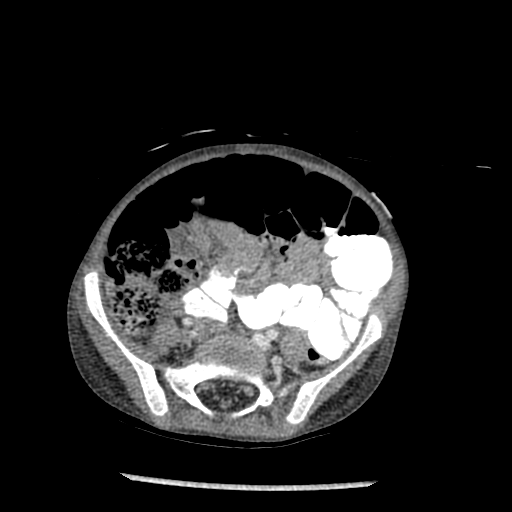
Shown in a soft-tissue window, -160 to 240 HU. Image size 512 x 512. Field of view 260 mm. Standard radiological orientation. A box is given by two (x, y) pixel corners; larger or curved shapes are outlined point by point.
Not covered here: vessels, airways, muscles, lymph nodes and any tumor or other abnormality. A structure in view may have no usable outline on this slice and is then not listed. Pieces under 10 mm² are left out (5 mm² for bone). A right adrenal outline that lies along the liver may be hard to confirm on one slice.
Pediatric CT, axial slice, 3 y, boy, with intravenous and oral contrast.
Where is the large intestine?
Outline (229, 153) (278, 156) (298, 164) (304, 173) (310, 170) (335, 178) (371, 207) (379, 222) (377, 233) (343, 235) (332, 231) (317, 238) (300, 238) (280, 264) (277, 246) (262, 234) (248, 234) (231, 221) (184, 217) (165, 231) (171, 255) (176, 259) (194, 261) (195, 275) (183, 290) (163, 300) (155, 333) (148, 344) (125, 339) (110, 315) (103, 293) (104, 251) (114, 220) (135, 195) (158, 178) (184, 166); (296, 339)-(325, 369).
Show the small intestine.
Outline (212, 222) (235, 226) (250, 238) (263, 238) (274, 248) (275, 262) (279, 266) (288, 261) (301, 241) (321, 240) (334, 234) (380, 237) (390, 248) (392, 275) (369, 306) (347, 350) (334, 361) (317, 348) (303, 328) (279, 322) (261, 329) (246, 327) (234, 301) (227, 310) (225, 324) (184, 313) (182, 295) (206, 274) (224, 251) (223, 246) (210, 235) (208, 227).
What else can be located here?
- Skeleton: outline (91, 272) (95, 272) (97, 275) (97, 287) (101, 306) (110, 329) (130, 353) (153, 368) (155, 379) (163, 392) (167, 406) (166, 411) (161, 415) (154, 413) (147, 402) (140, 378) (133, 364) (89, 308) (86, 298) (85, 277); outline (196, 363) (205, 366) (210, 364) (217, 367) (224, 366) (234, 371) (233, 374) (223, 375) (219, 373) (213, 377) (204, 379) (193, 386) (192, 389) (197, 398) (201, 404) (211, 412) (210, 414) (192, 405) (180, 396) (171, 386) (166, 377) (166, 372) (169, 368) (172, 370) (181, 369); outline (253, 377) (258, 377) (261, 380) (262, 385) (271, 393) (272, 399) (270, 403) (266, 405) (257, 404) (251, 411) (241, 415) (234, 415) (254, 405) (259, 397) (260, 387) (256, 383) (249, 380) (249, 378); outline (372, 315) (376, 316) (380, 322) (380, 336) (364, 348) (320, 388) (304, 417) (300, 421) (296, 423) (290, 422) (287, 417) (294, 407) (294, 403) (297, 399) (301, 387) (307, 382) (311, 382) (326, 376) (341, 365) (352, 354) (360, 343) (370, 316)
- Outer skin contour: outline (239, 146) (293, 148) (313, 154) (342, 172) (385, 210) (401, 241) (408, 267) (407, 297) (395, 347) (378, 386) (362, 405) (340, 421) (279, 442) (190, 436) (143, 423) (106, 403) (89, 387) (76, 366) (68, 337) (67, 309) (72, 281) (90, 245) (109, 220) (148, 180) (174, 160) (206, 148)